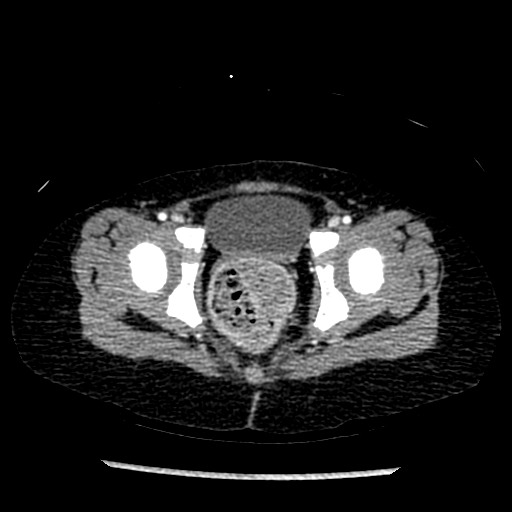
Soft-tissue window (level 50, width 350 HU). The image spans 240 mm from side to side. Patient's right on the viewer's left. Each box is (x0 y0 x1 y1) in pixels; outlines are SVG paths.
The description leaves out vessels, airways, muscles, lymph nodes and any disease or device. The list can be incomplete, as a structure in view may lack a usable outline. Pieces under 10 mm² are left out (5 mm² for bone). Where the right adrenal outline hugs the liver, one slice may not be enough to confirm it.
CT, axial slice, 4 y, male, IV and oral contrast given.
On this slice:
Urinary bladder: outline M264 195L287 196L307 206L309 227L303 242L295 251L285 255H266L220 250L210 242L205 222L214 205L231 197Z
Rectum: outline M240 257H257L273 262L289 273L296 289L295 304L287 323L275 340L258 352L246 351L229 341L215 326L208 311V283L213 269L224 260Z
Right proximal femur: (129 242 166 292)
Left proximal femur: (349 247 385 294)
Other bones: outline M183 262L189 264L197 263L198 265L193 282L192 292L195 306L201 318V321L194 327L175 316L169 315L166 311L168 308L169 296L181 282V265Z; (175 227 204 252); (310 231 338 256); outline M328 264L333 267L332 277L334 287L345 298L348 310L347 317L345 319L336 322L327 329L321 330L314 325L321 301V286L315 269L317 266L324 268Z
Skin surface: outline M253 160L300 161L355 174L447 223L468 242L491 280L500 316L489 358L468 389L410 411L326 431L299 435L213 432L153 421L83 397L46 381L27 365L12 330V299L28 261L54 227L71 215L144 180L179 170Z